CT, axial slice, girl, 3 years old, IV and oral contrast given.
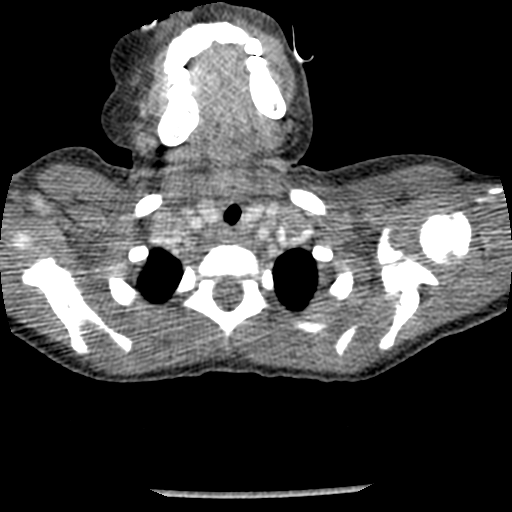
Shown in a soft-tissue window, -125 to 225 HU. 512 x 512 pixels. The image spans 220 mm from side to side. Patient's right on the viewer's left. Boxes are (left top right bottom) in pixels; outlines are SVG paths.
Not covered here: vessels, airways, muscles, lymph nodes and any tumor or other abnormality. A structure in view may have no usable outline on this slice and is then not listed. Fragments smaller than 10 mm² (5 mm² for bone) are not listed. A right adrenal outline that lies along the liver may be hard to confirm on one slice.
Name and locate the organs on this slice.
| Structure | Location |
|---|---|
| Right lung | (138 249 181 302); about 3.1 cm² on this slice |
| Spinal canal | (212 277 243 310) |
| Left lung | (273 248 317 310); about 4.0 cm² on this slice |
| Skeleton | outline M49 257L53 259L56 265L69 272L83 301L104 325L131 342L127 351L107 331L88 319H85L78 327L82 332L79 335L86 346V351L79 352L72 346L67 328L52 309L45 294L37 286L27 284L22 279L25 270L39 260Z; (109 277 135 304); (128 246 147 262); (135 194 161 216); outline M218 22L241 28L260 42V57L266 61V67L278 87L285 112L276 119L259 113L251 98L250 72L245 63L251 55L244 50L243 44L214 40L183 65L189 72L190 83L197 87L192 95L198 105V123L182 142L167 145L160 139L158 125L168 103L162 93L166 91L167 81L164 78L167 74L163 65L169 45L188 28Z; (178 267 196 291); outline M205 279L214 282L212 287V299L222 311L230 312L241 303L244 295V280H253L257 284V289L265 306L257 313L245 318L237 324L227 335L217 322L184 304L199 288L200 282Z; (198 245 258 276); (261 269 272 289); (290 189 325 214); (298 323 322 332); (312 245 332 261); (330 271 352 299); (336 328 354 354); outline M386 228L388 229L387 242L389 246L402 254L394 263L397 265L409 258L428 270L437 280V283L433 285L421 282L417 285L416 290L419 300L415 311L401 325L393 343L383 348L380 347V342L393 324L396 304L399 303L402 293L398 290L396 294L389 295L382 279V268L385 265L379 261L378 248Z; (420 212 470 263) |
| Outer skin contour | outline M205 1L243 2L269 16L284 32L298 53L307 77L312 109L309 154L317 165L335 167L387 155L425 154L452 160L484 173L498 183L510 206L507 211L511 230L510 302L498 314L434 343L378 375L357 381L211 373L159 381L110 382L69 370L18 336L1 305L4 300L0 280V233L4 211L1 206L12 182L30 163L55 150L68 147L107 150L102 111L110 88V59L115 46L131 32Z |